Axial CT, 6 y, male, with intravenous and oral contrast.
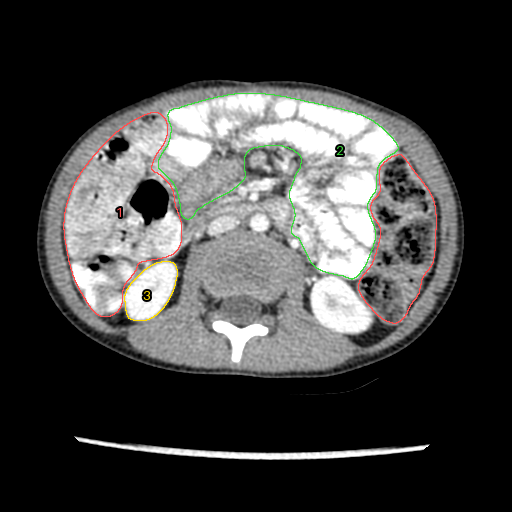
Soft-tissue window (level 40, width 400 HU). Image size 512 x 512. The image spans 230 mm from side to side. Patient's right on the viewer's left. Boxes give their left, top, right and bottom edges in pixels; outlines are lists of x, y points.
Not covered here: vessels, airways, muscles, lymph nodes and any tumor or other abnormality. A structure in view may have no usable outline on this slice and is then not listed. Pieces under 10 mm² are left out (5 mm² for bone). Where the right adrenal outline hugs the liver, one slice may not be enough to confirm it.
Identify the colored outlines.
1: large bowel
2: small bowel
3: right kidney
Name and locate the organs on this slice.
Large bowel: outline (150, 112) (160, 113) (167, 123) (165, 141) (151, 168) (173, 190) (181, 221) (181, 242) (171, 255) (140, 262) (124, 285) (118, 311) (110, 316) (100, 316) (90, 308) (72, 275) (64, 239) (65, 207) (74, 182) (98, 149) (124, 125); outline (397, 154) (406, 159) (429, 190) (435, 205) (436, 229) (433, 262) (421, 280) (419, 293) (405, 316) (392, 323) (378, 316) (365, 302) (358, 283) (372, 263) (380, 237) (380, 228) (370, 210) (371, 202) (380, 190) (379, 169) (384, 161)
Right kidney: left=124, top=261, right=177, bottom=320
Small bowel: outline (234, 93) (274, 94) (352, 111) (373, 120) (396, 142) (398, 149) (377, 168) (376, 189) (367, 204) (375, 240) (365, 266) (356, 277) (351, 279) (316, 268) (299, 239) (291, 233) (295, 214) (289, 190) (301, 158) (287, 147) (265, 145) (250, 149) (244, 157) (245, 177) (236, 187) (199, 208) (191, 218) (181, 215) (176, 189) (158, 168) (158, 159) (170, 137) (167, 114) (173, 108)
Duodenum: outline (277, 198) (284, 200) (288, 204) (290, 211) (290, 222) (284, 231) (277, 230) (269, 217) (259, 211) (246, 216) (237, 216) (230, 213) (219, 212) (208, 219) (205, 231) (201, 238) (198, 239) (196, 237) (196, 231) (200, 222) (205, 214) (213, 207) (233, 202) (261, 202)
Left kidney: outline (325, 276) (334, 276) (345, 281) (372, 311) (373, 321) (366, 329) (358, 333) (343, 333) (328, 329) (317, 321) (310, 305) (310, 293) (314, 283)
Bone: outline (218, 320) (228, 322) (238, 328) (244, 328) (249, 325) (257, 323) (266, 327) (268, 331) (265, 335) (252, 336) (244, 344) (239, 361) (235, 362) (231, 359) (232, 344) (230, 339) (225, 334) (216, 331) (212, 326) (212, 324)
Body surface (skin): outline (208, 79) (291, 80) (329, 86) (406, 116) (430, 137) (451, 174) (459, 196) (464, 226) (463, 252) (457, 278) (445, 304) (411, 343) (370, 365) (325, 377) (274, 379) (192, 374) (161, 369) (117, 353) (84, 334) (60, 311) (44, 283) (37, 249) (40, 209) (58, 164) (84, 132) (109, 114) (167, 88)